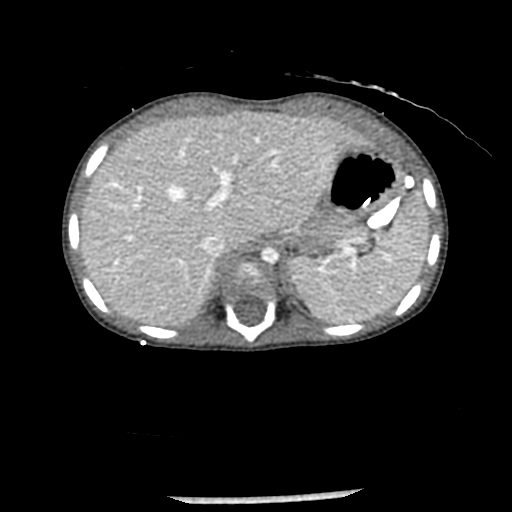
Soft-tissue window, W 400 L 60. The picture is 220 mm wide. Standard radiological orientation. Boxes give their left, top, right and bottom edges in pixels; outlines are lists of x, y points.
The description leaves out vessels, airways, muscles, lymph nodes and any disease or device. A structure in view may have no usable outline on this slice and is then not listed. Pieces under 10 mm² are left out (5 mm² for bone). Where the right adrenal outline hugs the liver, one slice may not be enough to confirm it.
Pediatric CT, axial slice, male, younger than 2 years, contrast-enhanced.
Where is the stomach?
Outline (361, 146) (377, 148) (402, 168) (403, 179) (398, 189) (322, 254) (285, 250) (279, 241) (280, 232) (296, 224) (312, 206) (335, 158); area 12.7 cm².
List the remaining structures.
- Liver: outline (248, 110) (331, 117) (360, 132) (371, 142) (350, 147) (333, 157) (313, 200) (296, 221) (222, 253) (215, 262) (209, 290) (190, 320) (179, 325) (159, 326) (120, 314) (108, 304) (91, 279) (81, 254) (81, 213) (94, 174) (122, 139) (146, 125) (173, 118); area 69.2 cm²
- Vertebral canal: left=234, top=294, right=266, bottom=323
- Left adrenal: outline (287, 257) (289, 262) (289, 276) (294, 289) (301, 300) (293, 295) (288, 286) (286, 278)
- Spleen: outline (412, 189) (421, 193) (425, 204) (428, 239) (423, 261) (410, 287) (389, 309) (363, 321) (331, 323) (317, 317) (292, 279) (291, 261) (299, 255) (334, 258) (368, 255) (388, 232); area 17.1 cm²
- Pancreas: outline (360, 224) (363, 224) (370, 232) (377, 232) (381, 236) (368, 251) (352, 255) (346, 255) (331, 251) (331, 249) (353, 228); area 1.7 cm²
- Large bowel: outline (406, 172) (410, 172) (413, 175) (415, 184) (413, 187) (409, 188) (405, 192) (385, 232) (382, 234) (377, 229) (372, 229) (367, 226) (366, 220) (368, 217) (385, 205) (399, 191) (404, 182); area 1.7 cm²
- Bone: left=69, top=214, right=78, bottom=248; left=83, top=279, right=107, bottom=311; left=85, top=146, right=107, bottom=175; left=140, top=326, right=175, bottom=338; outline (270, 302) (272, 302) (274, 306) (273, 320) (270, 325) (263, 329) (252, 340) (248, 340) (243, 334) (228, 324) (228, 306) (231, 308) (240, 324) (247, 327) (253, 327) (260, 324) (264, 320); left=326, top=323, right=361, bottom=335; left=396, top=285, right=420, bottom=314; left=423, top=179, right=435, bottom=207; left=427, top=234, right=439, bottom=264
- Body surface (skin): outline (308, 90) (337, 92) (375, 108) (417, 145) (431, 165) (447, 212) (447, 253) (439, 282) (427, 304) (404, 323) (368, 339) (339, 345) (265, 351) (156, 347) (123, 337) (99, 323) (78, 296) (62, 249) (62, 214) (66, 194) (88, 147) (117, 120) (164, 96) (182, 92) (215, 92) (267, 99)